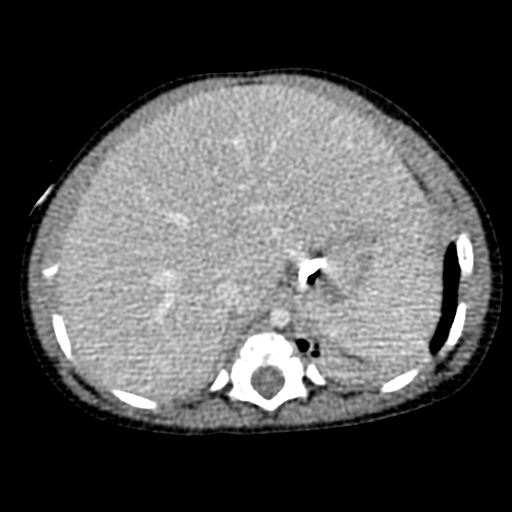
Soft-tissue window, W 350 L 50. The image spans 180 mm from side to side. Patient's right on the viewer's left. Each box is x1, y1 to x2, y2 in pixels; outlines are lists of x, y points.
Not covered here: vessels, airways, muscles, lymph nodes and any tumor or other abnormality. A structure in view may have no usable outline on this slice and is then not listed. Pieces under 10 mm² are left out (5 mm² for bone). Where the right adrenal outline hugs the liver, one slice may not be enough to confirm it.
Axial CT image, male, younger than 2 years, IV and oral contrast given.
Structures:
| Structure | Location |
|---|---|
| Liver | outline [240, 85, 286, 85, 309, 90, 349, 108, 371, 124, 394, 148, 418, 183, 435, 220, 439, 259, 419, 240, 395, 225, 387, 224, 375, 230, 358, 217, 341, 217, 332, 222, 312, 246, 287, 263, 279, 281, 270, 290, 233, 307, 214, 369, 199, 390, 181, 397, 162, 399, 112, 387, 95, 378, 84, 367, 71, 343, 60, 310, 59, 265, 76, 209, 97, 170, 132, 133, 182, 100]; about 85.7 cm² on this slice |
| Spinal canal | x1=252 y1=367 x2=283 y2=394 |
| Stomach | outline [348, 219, 361, 222, 371, 231, 367, 263, 355, 288, 338, 299, 314, 297, 297, 290, 289, 281, 294, 265, 318, 244, 333, 225]; about 5.5 cm² on this slice |
| Spleen | outline [386, 228, 407, 235, 430, 255, 440, 279, 440, 306, 431, 333, 416, 352, 396, 359, 367, 359, 348, 353, 328, 340, 314, 325, 305, 306, 314, 300, 333, 303, 348, 298, 364, 278, 376, 238]; about 13.4 cm² on this slice |
| Left lung | outline [451, 247, 455, 252, 458, 268, 457, 282, 454, 288, 455, 310, 453, 318, 447, 328, 444, 340, 434, 350, 432, 349, 431, 344, 444, 315, 443, 307, 445, 297, 445, 261, 446, 255]; about 1.4 cm² on this slice |
| Skeleton | x1=45 y1=267 x2=55 y2=275; x1=53 y1=315 x2=70 y2=357; x1=113 y1=390 x2=155 y2=408; x1=211 y1=370 x2=228 y2=389; outline [265, 333, 280, 335, 291, 346, 292, 350, 289, 356, 297, 358, 302, 366, 303, 373, 300, 380, 305, 390, 304, 395, 286, 399, 273, 409, 267, 409, 230, 394, 234, 387, 231, 378, 232, 368, 241, 356, 241, 349, 250, 337] with a hole [268, 365, 279, 367, 285, 377, 284, 386, 270, 400, 261, 397, 250, 385, 252, 371, 258, 366]; x1=306 y1=364 x2=323 y2=383; x1=382 y1=370 x2=416 y2=391; x1=447 y1=303 x2=465 y2=345; x1=457 y1=234 x2=472 y2=273 |
| Outer skin contour | outline [292, 66, 318, 68, 346, 76, 399, 105, 439, 143, 477, 191, 495, 231, 503, 272, 499, 321, 479, 368, 466, 385, 446, 399, 401, 415, 330, 429, 255, 435, 171, 435, 121, 427, 85, 413, 46, 376, 32, 351, 24, 327, 20, 266, 34, 207, 100, 126, 152, 88, 191, 74] |